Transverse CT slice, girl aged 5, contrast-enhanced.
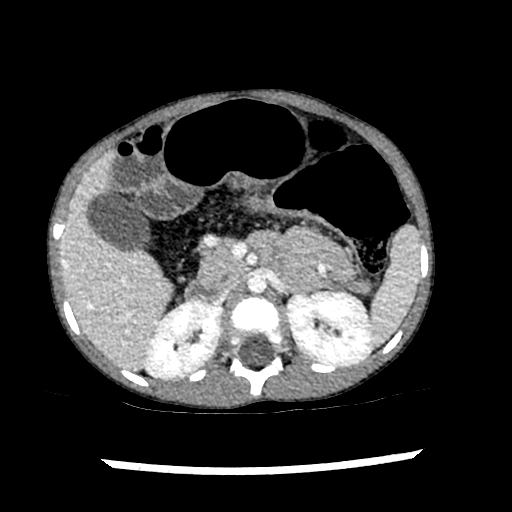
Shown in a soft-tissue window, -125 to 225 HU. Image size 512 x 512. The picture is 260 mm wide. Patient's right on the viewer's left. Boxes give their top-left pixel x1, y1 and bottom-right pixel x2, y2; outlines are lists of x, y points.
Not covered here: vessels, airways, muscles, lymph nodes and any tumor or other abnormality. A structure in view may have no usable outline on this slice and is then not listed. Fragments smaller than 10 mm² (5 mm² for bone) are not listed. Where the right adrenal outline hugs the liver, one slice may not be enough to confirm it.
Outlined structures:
- Spinal canal: x1=239 y1=336 x2=273 y2=367
- Liver: outline [111, 150, 115, 151, 115, 158, 109, 186, 89, 199, 84, 210, 85, 222, 110, 247, 150, 256, 173, 289, 148, 341, 143, 366, 138, 371, 122, 367, 106, 357, 85, 334, 70, 303, 60, 266, 60, 246, 72, 197, 87, 171]
- Gallbladder: outline [102, 192, 117, 194, 125, 198, 143, 214, 149, 226, 151, 245, 128, 250, 118, 249, 102, 239, 91, 228, 87, 220, 87, 207, 92, 198]
- Spleen: outline [409, 224, 419, 232, 418, 278, 415, 295, 399, 326, 383, 345, 375, 349, 371, 306, 390, 264, 392, 239, 402, 227]
- Stomach: outline [226, 98, 273, 101, 290, 109, 306, 133, 307, 147, 302, 165, 272, 182, 261, 182, 232, 172, 219, 184, 199, 187, 173, 176, 161, 159, 162, 145, 170, 125, 186, 114]
- Pancreas: x1=200 y1=237 x2=245 y2=286; x1=349 y1=280 x2=372 y2=294
- Duodenum: x1=184 y1=276 x2=219 y2=298
- Small intestine: outline [162, 120, 167, 122, 159, 153, 163, 168, 178, 182, 199, 188, 205, 193, 197, 206, 171, 219, 157, 219, 148, 215, 111, 186, 118, 144]; x1=227 y1=175 x2=272 y2=192; outline [296, 225, 317, 230, 342, 248, 356, 273, 356, 278, 348, 283, 346, 290, 318, 288, 292, 293, 275, 271, 259, 263, 258, 254, 246, 243, 246, 236, 253, 232, 269, 229, 281, 234] with a hole [319, 262, 329, 263, 334, 267, 333, 271, 327, 273, 327, 278, 319, 276]
- Large intestine: outline [315, 118, 336, 120, 374, 147, 391, 167, 411, 208, 411, 219, 391, 236, 386, 267, 377, 277, 368, 278, 359, 273, 349, 244, 330, 227, 309, 219, 265, 215, 242, 207, 242, 197, 269, 195, 281, 180, 304, 165, 309, 153, 306, 124]
- Right kidney: outline [193, 300, 208, 302, 222, 310, 220, 336, 212, 356, 200, 368, 182, 378, 163, 379, 151, 376, 145, 368, 145, 357, 158, 324, 166, 314]
- Left kidney: outline [324, 290, 350, 294, 365, 309, 371, 348, 368, 355, 354, 365, 336, 366, 314, 361, 294, 341, 286, 302, 297, 294]
- Bones: x1=54 y1=224 x2=63 y2=237; x1=64 y1=304 x2=78 y2=331; x1=123 y1=371 x2=146 y2=385; x1=191 y1=370 x2=204 y2=381; outline [276, 359, 278, 359, 281, 363, 280, 369, 274, 375, 270, 376, 265, 380, 260, 391, 257, 394, 251, 392, 251, 385, 247, 379, 236, 375, 231, 369, 232, 363, 235, 360, 237, 360, 246, 369, 257, 372, 270, 365]; x1=232 y1=298 x2=279 y2=342; x1=312 y1=364 x2=332 y2=372; x1=384 y1=333 x2=400 y2=351; x1=420 y1=248 x2=427 y2=274
- Skin surface: outline [265, 90, 298, 92, 322, 100, 377, 129, 403, 155, 421, 187, 431, 224, 434, 277, 427, 309, 414, 336, 392, 362, 353, 389, 329, 399, 304, 403, 260, 403, 233, 409, 194, 409, 145, 399, 117, 385, 94, 368, 72, 343, 60, 322, 50, 290, 46, 258, 47, 227, 54, 199, 68, 170, 89, 147, 152, 110, 204, 94]